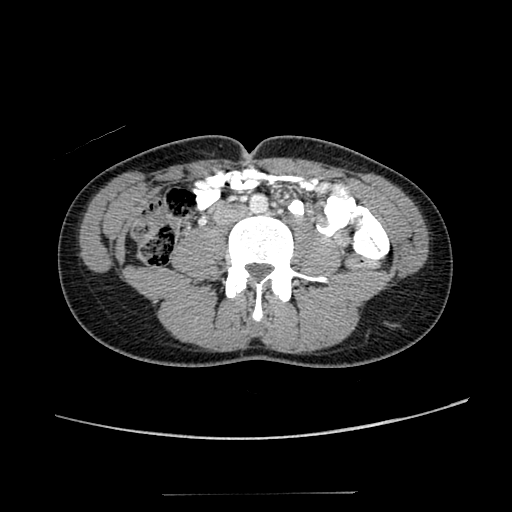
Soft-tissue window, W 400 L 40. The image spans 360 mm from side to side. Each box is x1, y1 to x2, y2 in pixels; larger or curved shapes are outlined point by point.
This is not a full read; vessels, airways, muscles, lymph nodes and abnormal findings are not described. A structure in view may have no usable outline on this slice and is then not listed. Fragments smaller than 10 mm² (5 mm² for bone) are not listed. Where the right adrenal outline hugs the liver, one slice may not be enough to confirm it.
Transverse CT slice, 16-year-old female, with intravenous and oral contrast.
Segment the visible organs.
Small intestine: outline [249, 165, 282, 175, 343, 183, 354, 200, 367, 208, 381, 225, 390, 242, 389, 251, 379, 258, 358, 251, 353, 242, 344, 249, 323, 235, 316, 224, 323, 218, 326, 200, 291, 183, 262, 184, 249, 190, 236, 190, 214, 205, 202, 220, 194, 182, 221, 170]; x1=287 y1=199 x2=314 y2=215; 31.4 cm². The large intestine is at outline [173, 184, 186, 184, 193, 190, 197, 203, 197, 222, 194, 227, 187, 229, 181, 235, 165, 265, 146, 265, 137, 255, 136, 242, 130, 231, 130, 225, 147, 200]; x1=346 y1=252 x2=379 y2=271; 21.2 cm². The bones are at outline [265, 215, 280, 221, 291, 233, 293, 251, 289, 262, 290, 268, 296, 274, 301, 274, 309, 278, 323, 277, 325, 280, 311, 280, 297, 274, 293, 275, 290, 280, 291, 294, 286, 301, 283, 301, 274, 293, 272, 281, 268, 278, 261, 284, 262, 315, 256, 319, 253, 317, 256, 302, 256, 285, 269, 275, 274, 267, 268, 263, 247, 263, 244, 267, 249, 275, 246, 278, 245, 287, 233, 297, 229, 297, 226, 294, 225, 287, 228, 270, 232, 265, 231, 258, 227, 256, 229, 255, 228, 242, 232, 229, 240, 221, 248, 217]. The skin surface is at outline [206, 135, 226, 136, 248, 148, 275, 136, 325, 140, 371, 158, 419, 187, 439, 212, 451, 246, 449, 294, 434, 325, 402, 351, 350, 367, 307, 367, 263, 359, 205, 367, 162, 365, 134, 359, 92, 337, 70, 310, 58, 273, 58, 242, 70, 205, 93, 178, 111, 166, 168, 142].